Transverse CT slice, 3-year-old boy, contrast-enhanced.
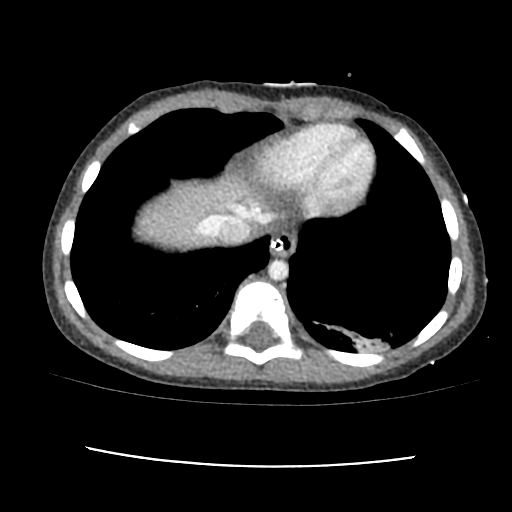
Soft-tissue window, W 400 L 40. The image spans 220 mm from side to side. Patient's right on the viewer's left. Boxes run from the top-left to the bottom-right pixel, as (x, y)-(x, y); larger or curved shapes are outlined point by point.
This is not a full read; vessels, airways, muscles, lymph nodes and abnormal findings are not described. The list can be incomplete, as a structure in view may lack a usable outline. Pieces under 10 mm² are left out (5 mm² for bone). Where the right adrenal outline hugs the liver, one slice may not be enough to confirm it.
Anatomy:
Right lung at outline (189, 108) (208, 108) (223, 114) (264, 112) (274, 116) (282, 125) (234, 151) (214, 173) (188, 177) (169, 175) (164, 187) (135, 206) (127, 227) (129, 243) (142, 247) (156, 260) (157, 254) (179, 256) (214, 248) (227, 250) (268, 237) (269, 258) (263, 267) (248, 273) (237, 284) (227, 312) (207, 336) (184, 347) (155, 349) (121, 339) (92, 318) (74, 282) (70, 255) (82, 201) (108, 157) (123, 142) (161, 116). Liver at outline (240, 152) (244, 153) (245, 171) (255, 190) (274, 208) (298, 219) (293, 231) (268, 232) (238, 245) (210, 245) (177, 252) (163, 251) (132, 237) (137, 209) (165, 190) (172, 180) (213, 178). Heart: outline (327, 119) (349, 120) (369, 140) (375, 152) (376, 165) (367, 194) (361, 204) (338, 216) (303, 217) (285, 211) (256, 188) (248, 172) (246, 155) (269, 136). The spinal canal is at (248, 326)-(270, 347). Esophagus at outline (281, 233) (288, 233) (296, 238) (295, 249) (288, 257) (273, 255) (270, 251) (271, 240) (273, 237). Left lung at outline (363, 120) (382, 128) (421, 167) (433, 187) (449, 237) (447, 290) (437, 312) (410, 339) (397, 346) (389, 341) (394, 338) (391, 331) (387, 337) (367, 337) (338, 323) (313, 319) (312, 324) (338, 332) (350, 340) (348, 344) (352, 350) (341, 351) (327, 347) (308, 332) (288, 300) (288, 279) (290, 258) (298, 249) (300, 233) (306, 224) (343, 218) (368, 204) (378, 175) (378, 156) (372, 140) (359, 123). The skeleton is at (61, 221)-(73, 253); (64, 281)-(84, 316); (82, 162)-(99, 191); outline (117, 341) (127, 342) (152, 350) (170, 352) (171, 354) (169, 357) (162, 360) (146, 360) (123, 350) (117, 345); (128, 123)-(138, 132); outline (253, 282) (268, 283) (281, 296) (292, 347) (301, 353) (298, 358) (274, 357) (258, 364) (245, 357) (226, 353) (225, 349) (231, 343) (249, 347) (256, 353) (261, 353) (270, 347) (283, 343) (282, 338) (262, 319) (255, 319) (242, 331) (232, 336) (231, 317) (235, 310) (237, 296) (243, 287); outline (330, 351) (351, 354) (371, 353) (380, 356) (381, 360) (369, 366) (353, 366) (342, 363) (337, 360) (330, 353); (395, 129)-(423, 162); (414, 311)-(447, 345); (442, 200)-(458, 239); (449, 257)-(462, 293). The outer skin contour is at outline (201, 81) (307, 82) (342, 86) (374, 98) (419, 125) (449, 165) (481, 237) (486, 296) (481, 315) (467, 337) (446, 355) (395, 381) (356, 391) (320, 394) (199, 390) (161, 385) (116, 369) (71, 342) (52, 316) (43, 280) (44, 243) (64, 183) (88, 144) (130, 103) (156, 90).